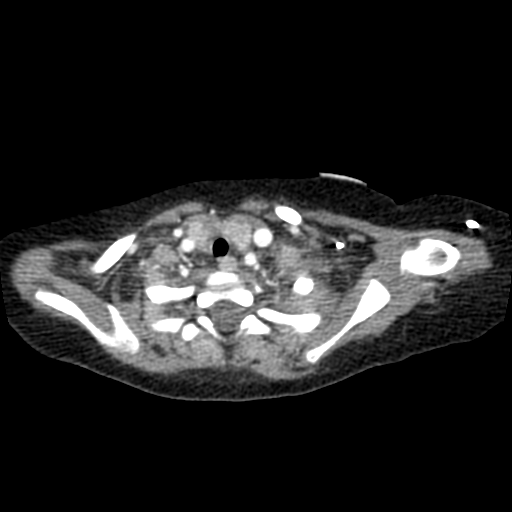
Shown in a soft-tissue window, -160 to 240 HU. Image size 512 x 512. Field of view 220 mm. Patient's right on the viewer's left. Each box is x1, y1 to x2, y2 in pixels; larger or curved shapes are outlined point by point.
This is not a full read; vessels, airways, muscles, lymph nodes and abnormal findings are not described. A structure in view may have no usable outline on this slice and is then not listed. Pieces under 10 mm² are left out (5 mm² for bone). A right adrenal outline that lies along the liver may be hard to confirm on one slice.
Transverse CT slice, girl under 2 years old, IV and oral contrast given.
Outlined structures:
- Vertebral canal: x1=210 y1=299 x2=242 y2=329
- Esophagus: x1=217 y1=257 x2=237 y2=271
- Bone: outline [39, 291, 56, 294, 68, 299, 80, 309, 95, 327, 109, 336, 114, 334, 115, 326, 108, 306, 114, 307, 124, 323, 137, 339, 137, 349, 132, 351, 131, 349, 127, 348, 128, 346, 125, 343, 115, 346, 102, 342, 76, 317, 38, 299, 36, 297, 36, 293]; outline [131, 235, 134, 236, 131, 242, 131, 247, 128, 248, 113, 264, 100, 272, 95, 271, 93, 269, 98, 260, 112, 244, 119, 239]; x1=146 y1=284 x2=193 y2=303; x1=152 y1=318 x2=183 y2=331; x1=182 y1=324 x2=199 y2=339; outline [239, 287, 251, 293, 253, 299, 250, 305, 243, 306, 226, 297, 217, 299, 207, 307, 200, 307, 197, 303, 198, 295, 203, 292, 209, 291, 221, 293]; x1=198 y1=316 x2=216 y2=335; x1=208 y1=275 x2=228 y2=285; x1=240 y1=315 x2=269 y2=334; outline [263, 308, 289, 315, 314, 313, 319, 316, 319, 322, 310, 331, 299, 332, 296, 331, 295, 328, 289, 324, 278, 323, 261, 316, 258, 313, 258, 311]; x1=275 y1=206 x2=300 y2=225; x1=293 y1=276 x2=313 y2=294; outline [372, 279, 379, 282, 386, 289, 389, 294, 388, 301, 371, 315, 355, 323, 314, 361, 310, 361, 306, 356, 307, 353, 310, 350, 320, 346, 331, 339, 346, 325, 356, 310, 362, 295, 369, 285, 370, 280]; x1=401 y1=239 x2=459 y2=274
- Body surface (skin): outline [328, 173, 357, 179, 397, 199, 452, 195, 486, 204, 509, 217, 510, 303, 496, 324, 468, 341, 368, 369, 307, 393, 247, 401, 196, 401, 148, 393, 36, 351, 16, 332, 1, 303, 0, 241, 4, 234, 199, 180]